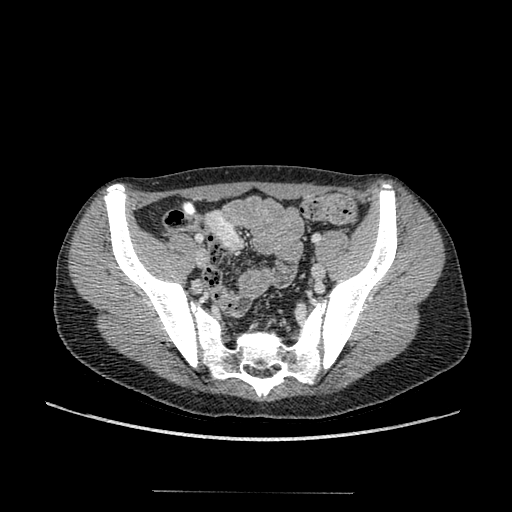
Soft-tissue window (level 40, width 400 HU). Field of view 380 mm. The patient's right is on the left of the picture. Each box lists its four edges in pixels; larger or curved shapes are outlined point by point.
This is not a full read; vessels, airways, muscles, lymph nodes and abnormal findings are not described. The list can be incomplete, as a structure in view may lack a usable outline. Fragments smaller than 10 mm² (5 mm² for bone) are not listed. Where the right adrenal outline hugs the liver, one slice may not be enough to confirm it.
Axial CT, 15-year-old male, with intravenous and oral contrast.
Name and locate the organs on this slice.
- Small intestine: outline (251, 195) (270, 197) (285, 208) (295, 206) (298, 209) (305, 223) (301, 237) (303, 249) (292, 283) (268, 288) (237, 318) (224, 314) (209, 298) (210, 291) (201, 283) (201, 271) (211, 261) (202, 233) (166, 231) (160, 219) (167, 209) (178, 207) (183, 200) (191, 201) (199, 212) (206, 213) (231, 200) (242, 200)
- Large intestine: outline (329, 192) (344, 194) (354, 200) (357, 205) (357, 214) (353, 222) (347, 224) (336, 224) (328, 221) (315, 221) (307, 219) (302, 214) (299, 207) (301, 202)
- Bones: outline (114, 184) (124, 188) (127, 227) (139, 261) (157, 279) (178, 283) (184, 291) (187, 306) (190, 309) (191, 303) (199, 306) (219, 324) (220, 341) (228, 350) (234, 350) (238, 338) (244, 334) (273, 334) (289, 348) (298, 341) (303, 323) (315, 305) (325, 301) (326, 307) (332, 290) (340, 281) (358, 274) (369, 261) (379, 227) (379, 194) (382, 190) (393, 191) (394, 194) (397, 240) (394, 259) (366, 296) (350, 336) (332, 364) (327, 368) (323, 366) (324, 311) (316, 346) (319, 367) (312, 382) (302, 382) (287, 375) (265, 395) (258, 395) (242, 379) (213, 375) (205, 362) (196, 317) (190, 309) (197, 350) (197, 364) (192, 366) (163, 328) (147, 294) (120, 268) (113, 254) (104, 199) (107, 189) with a hole (266, 362) (269, 365) (278, 363) (282, 369) (270, 378) (259, 378) (241, 368) (249, 363) (262, 369); left=383, top=184, right=390, bottom=187
- Skin surface: outline (249, 164) (301, 166) (344, 174) (386, 174) (397, 178) (420, 196) (445, 226) (461, 269) (471, 335) (467, 351) (460, 361) (429, 381) (370, 407) (324, 419) (268, 419) (187, 413) (113, 383) (77, 360) (63, 343) (56, 327) (54, 289) (60, 247) (72, 221) (89, 197) (104, 184) (118, 178) (153, 178) (197, 168)